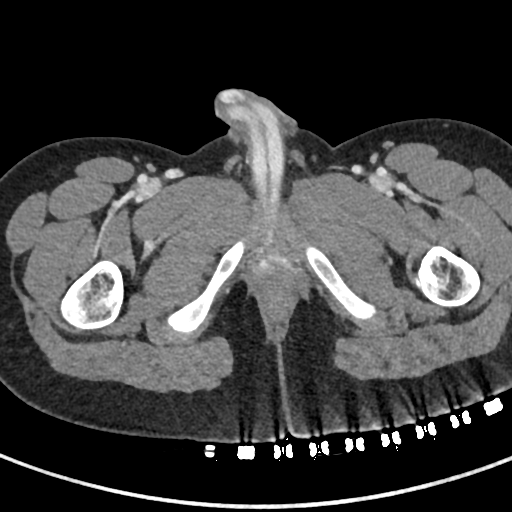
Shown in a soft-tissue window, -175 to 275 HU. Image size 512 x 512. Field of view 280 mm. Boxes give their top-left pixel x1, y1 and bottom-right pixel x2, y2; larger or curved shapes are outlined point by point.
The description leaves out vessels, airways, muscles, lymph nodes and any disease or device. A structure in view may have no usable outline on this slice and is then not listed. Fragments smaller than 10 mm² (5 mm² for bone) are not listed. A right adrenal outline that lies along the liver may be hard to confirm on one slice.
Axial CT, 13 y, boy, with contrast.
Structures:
- Upper right femur: outline [102, 260, 114, 263, 120, 273, 123, 299, 118, 314, 110, 324, 103, 327, 94, 329, 76, 327, 63, 316, 61, 302, 72, 284]; area 9.6 cm²
- Upper left femur: outline [434, 245, 447, 249, 469, 263, 479, 276, 477, 291, 460, 305, 442, 305, 432, 301, 416, 282, 416, 274, 420, 263, 428, 250]; area 8.4 cm²
- Remaining bones: outline [238, 242, 241, 242, 243, 245, 241, 257, 231, 273, 217, 289, 203, 320, 195, 329, 189, 332, 175, 330, 168, 323, 169, 317, 195, 300, 204, 292, 223, 256]; outline [309, 247, 315, 248, 321, 252, 345, 285, 357, 297, 373, 307, 374, 312, 371, 316, 366, 318, 356, 317, 332, 293, 310, 264, 306, 253]
- Body surface (skin): outline [235, 88, 266, 98, 302, 126, 331, 142, 416, 118, 459, 120, 510, 141, 510, 389, 472, 405, 453, 409, 449, 414, 427, 416, 414, 425, 390, 426, 381, 431, 334, 432, 308, 439, 288, 433, 274, 442, 236, 443, 143, 437, 76, 425, 31, 407, 1, 386, 1, 173, 39, 148, 86, 136, 131, 138, 183, 153, 194, 150, 219, 133, 221, 125, 216, 100, 223, 92]